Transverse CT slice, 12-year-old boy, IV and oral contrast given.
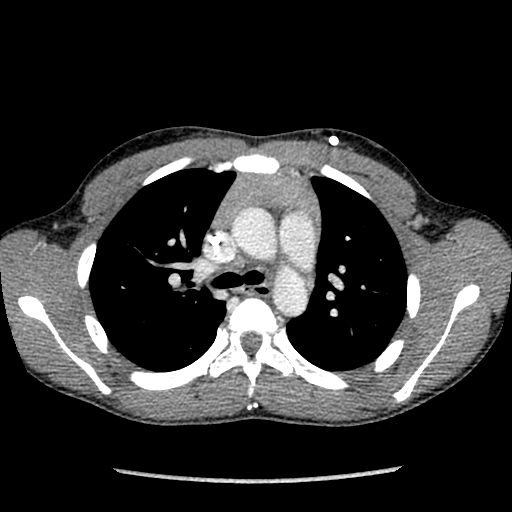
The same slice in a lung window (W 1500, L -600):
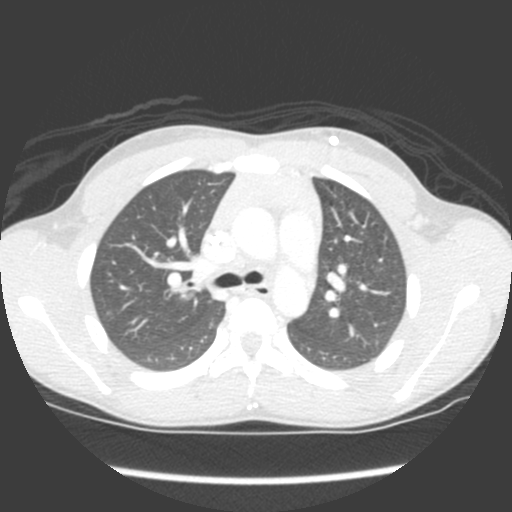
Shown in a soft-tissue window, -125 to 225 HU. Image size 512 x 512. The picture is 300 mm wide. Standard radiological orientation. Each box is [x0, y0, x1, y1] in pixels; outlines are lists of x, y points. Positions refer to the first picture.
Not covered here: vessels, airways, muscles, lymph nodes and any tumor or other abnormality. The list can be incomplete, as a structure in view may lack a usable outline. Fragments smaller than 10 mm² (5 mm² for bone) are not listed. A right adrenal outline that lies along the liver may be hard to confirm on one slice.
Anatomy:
- Spinal canal: [240, 331, 261, 352]
- Right lung: outline 184,170 206,170 214,174 231,172 234,175 203,233 199,251 194,255 190,253 183,227 165,244 170,248 178,244 188,257 186,261 169,258 160,261 157,251 148,257 137,246 126,245 154,268 169,271 167,284 171,293 187,299 193,292 206,290 213,300 223,303 225,311 215,328 213,340 197,358 176,369 151,369 125,355 108,336 94,305 90,274 100,240 122,209 146,186; [182, 273, 189, 279]
- Left lung: outline 314,178 333,180 368,200 392,232 405,268 405,306 396,327 376,356 347,369 328,369 313,363 292,344 288,335 288,324 308,308 318,276 322,207 312,182 with a hole 340,263 347,267 344,276 346,288 334,302 328,302 324,294 331,286 325,276 335,271 with a hole 331,307 340,311 336,318 328,314
- Thymus: outline 243,173 289,175 304,178 317,199 320,219 316,221 310,212 303,209 281,207 262,202 248,203 231,213 225,212 220,204 238,175
- Esophagus: [238, 284, 271, 298]
- Skeleton: outline 23,296 31,296 39,301 57,335 67,349 87,363 93,369 99,380 108,388 108,392 103,392 92,378 72,359 59,344 54,334 47,325 41,320 31,317 22,310 18,301; [78, 246, 95, 285]; outline 89,316 93,318 101,326 105,333 106,341 104,351 100,350 95,344 88,331 86,326 86,318; outline 250,298 263,302 273,314 276,328 266,332 270,338 283,330 291,346 305,360 333,374 343,385 337,389 322,387 294,371 286,375 265,362 260,364 253,384 240,364 217,376 207,371 168,389 146,389 134,381 133,376 138,372 172,372 196,361 210,348 219,330 229,335 234,332 230,317 238,305 with a hole 245,330 264,334 255,364 246,361 240,345 239,334; outline 184,158 187,160 187,163 181,168 163,175 153,181 146,182 146,179 155,171 172,162; [217, 155, 278, 173]; outline 325,166 333,168 348,176 359,184 366,193 363,194 340,181 325,175 322,172 322,169; outline 396,341 401,342 401,349 399,354 388,367 382,370 378,370 376,368 376,363 379,357 392,343; outline 470,285 476,286 479,290 476,299 456,314 449,325 449,328 447,330 441,346 419,374 410,393 404,399 398,400 395,397 395,394 416,372 444,336 450,322 452,310 458,293 463,288; [407, 277, 419, 315]
- Outer skin contour: outline 175,126 203,126 254,135 307,128 353,132 390,151 434,196 491,218 510,233 511,280 510,299 497,337 487,353 456,384 418,407 384,421 350,427 298,426 256,419 209,426 148,425 112,415 39,381 20,355 1,299 1,232 59,207 94,165 120,144 146,132